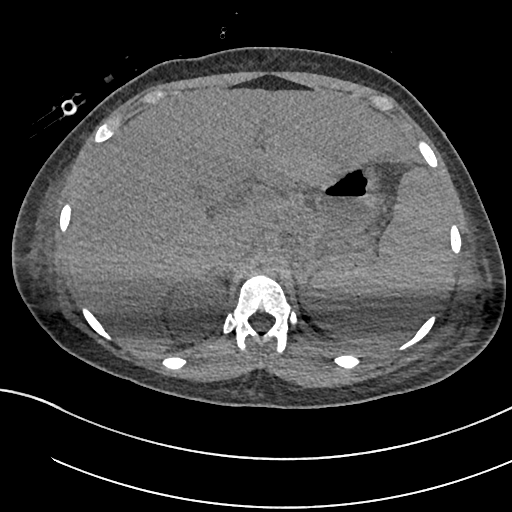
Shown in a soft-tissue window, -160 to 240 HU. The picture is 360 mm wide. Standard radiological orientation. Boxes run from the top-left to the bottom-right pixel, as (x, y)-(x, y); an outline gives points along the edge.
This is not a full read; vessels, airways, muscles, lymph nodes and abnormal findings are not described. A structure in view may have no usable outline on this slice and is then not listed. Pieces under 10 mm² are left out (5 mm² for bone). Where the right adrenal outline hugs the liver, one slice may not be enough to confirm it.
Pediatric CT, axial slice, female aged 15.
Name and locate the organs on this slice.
| Label | Position |
|---|---|
| Vertebral canal | outline (257, 312) (268, 314) (274, 318) (273, 324) (267, 330) (256, 330) (249, 323) (248, 319) |
| Liver | outline (212, 89) (321, 91) (352, 99) (384, 114) (425, 163) (361, 161) (343, 168) (308, 195) (275, 192) (257, 199) (255, 215) (259, 219) (277, 220) (283, 228) (285, 243) (253, 249) (224, 279) (177, 282) (164, 305) (164, 325) (172, 346) (160, 358) (141, 359) (111, 337) (83, 303) (74, 285) (67, 254) (72, 195) (91, 155) (127, 122) (175, 96); area 241.2 cm² |
| Spleen | outline (412, 165) (420, 165) (430, 172) (447, 210) (447, 235) (455, 264) (451, 289) (427, 319) (401, 343) (384, 349) (351, 345) (323, 326) (310, 301) (309, 285) (319, 270) (362, 265) (374, 258) (382, 235) (392, 220) (402, 179); area 73.8 cm² |
| Stomach | outline (360, 164) (372, 165) (377, 176) (375, 221) (371, 229) (363, 235) (352, 238) (334, 236) (320, 224) (316, 215) (316, 201) (324, 184) (348, 168); area 18.2 cm² |
| Pancreas | outline (273, 194) (301, 198) (309, 206) (319, 226) (335, 238) (353, 240) (365, 236) (373, 237) (376, 243) (373, 257) (358, 264) (312, 269) (294, 251) (285, 224) (276, 217) (260, 217) (256, 213) (257, 203); area 20.4 cm² |
| Left adrenal | outline (299, 285) (304, 286) (305, 297) (310, 310) (308, 314) (306, 314) (303, 311) (300, 304) (298, 292); area 1.1 cm² |
| Right kidney | outline (206, 282) (221, 283) (227, 292) (223, 317) (218, 327) (208, 337) (190, 345) (181, 345) (173, 339) (168, 329) (166, 319) (168, 301) (174, 288) (179, 284); area 15.5 cm² |
| Bone | outline (66, 205) (70, 208) (70, 218) (66, 228) (63, 230) (60, 226) (60, 214); outline (85, 309) (100, 324) (103, 330) (109, 336) (108, 338) (97, 332) (90, 325) (84, 315) (83, 311); outline (110, 120) (115, 120) (118, 123) (117, 127) (109, 137) (102, 141) (96, 141) (97, 131) (100, 127); (146, 91)-(163, 102); outline (172, 357) (180, 358) (185, 362) (176, 369) (169, 368) (163, 362) (167, 358); outline (255, 276) (264, 276) (273, 280) (280, 287) (289, 306) (286, 320) (285, 346) (281, 351) (278, 351) (278, 339) (274, 335) (263, 341) (264, 336) (276, 321) (276, 318) (264, 309) (257, 308) (247, 318) (250, 327) (259, 338) (258, 342) (248, 333) (243, 341) (245, 346) (241, 348) (236, 338) (237, 327) (234, 325) (228, 331) (224, 331) (224, 324) (228, 315) (230, 314) (232, 318) (234, 317) (243, 285); (290, 312)-(296, 322); outline (345, 355) (355, 358) (358, 362) (350, 368) (346, 368) (339, 365) (335, 361) (336, 358); outline (373, 96) (386, 98) (391, 102) (391, 107) (385, 110) (380, 109) (372, 100); outline (432, 317) (434, 319) (433, 323) (425, 335) (412, 344) (401, 349) (400, 348) (411, 340) (419, 329); outline (422, 142) (426, 144) (433, 152) (436, 158) (435, 166) (431, 166) (426, 161) (420, 151) (420, 144); outline (452, 226) (455, 226) (457, 228) (461, 242) (459, 250) (457, 252) (452, 249) (450, 241) (450, 231) |
| Body surface (skin) | outline (248, 46) (315, 50) (366, 64) (408, 90) (455, 149) (471, 177) (499, 247) (505, 273) (505, 302) (501, 319) (489, 342) (448, 377) (416, 391) (342, 407) (276, 409) (213, 405) (159, 393) (97, 369) (63, 349) (30, 312) (14, 280) (12, 238) (24, 197) (56, 147) (89, 110) (157, 64) (173, 58) (191, 58) |